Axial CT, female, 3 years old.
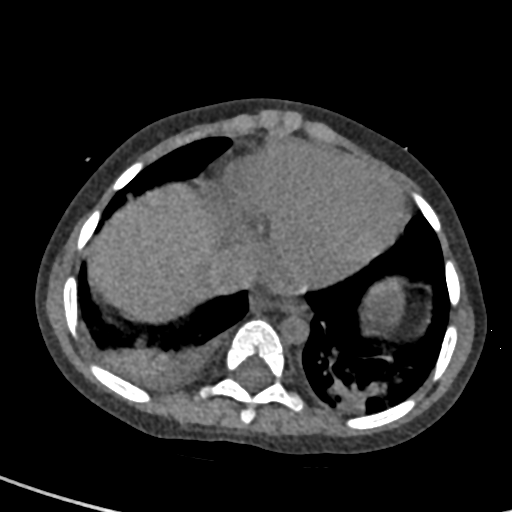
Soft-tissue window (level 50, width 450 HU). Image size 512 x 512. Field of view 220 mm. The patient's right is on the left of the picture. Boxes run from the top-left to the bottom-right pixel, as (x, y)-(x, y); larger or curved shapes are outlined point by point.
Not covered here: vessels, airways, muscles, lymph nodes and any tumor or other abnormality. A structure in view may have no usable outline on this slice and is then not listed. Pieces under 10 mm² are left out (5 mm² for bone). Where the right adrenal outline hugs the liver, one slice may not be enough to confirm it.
Outlined structures:
[{"structure": "vertebral canal", "location": ["(236, 357)-(271, 392)"]},
{"structure": "right lung", "location": ["(80, 273)-(97, 317)", "outline (207, 138) (227, 138) (230, 144) (196, 175) (167, 179) (144, 189) (140, 193) (127, 191) (124, 201) (108, 216) (105, 215) (108, 205) (116, 194) (144, 169) (179, 148)"]},
{"structure": "left lung", "location": ["outline (416, 216) (427, 221) (439, 243) (449, 301) (447, 322) (435, 362) (420, 384) (405, 398) (399, 399) (396, 394) (407, 385) (402, 371) (418, 370) (425, 364) (415, 367) (404, 363) (399, 369) (393, 371) (392, 368) (397, 354) (407, 348) (415, 348) (426, 335) (434, 317) (434, 285) (427, 277) (406, 267) (385, 271) (367, 284) (353, 309) (356, 333) (372, 352) (349, 355) (360, 360) (380, 361) (380, 371) (360, 384) (358, 375) (347, 365) (342, 370) (351, 377) (347, 382) (333, 369) (342, 351) (333, 344) (327, 351) (318, 348) (319, 357) (315, 362) (319, 366) (324, 365) (321, 375) (330, 380) (324, 397) (321, 397) (308, 379) (302, 355) (312, 323) (319, 323) (324, 336) (328, 324) (308, 302) (308, 293) (327, 291) (370, 274) (397, 252) (397, 246) (400, 250) (408, 244) (406, 228)"]},
{"structure": "heart", "location": ["outline (270, 142) (296, 142) (331, 150) (373, 166) (391, 177) (403, 190) (408, 203) (405, 222) (395, 239) (347, 275) (306, 291) (278, 294) (250, 276) (222, 240) (214, 195) (220, 175) (232, 157) (254, 152)"]},
{"structure": "esophagus", "location": ["(276, 298)-(306, 315)"]},
{"structure": "liver", "location": ["outline (172, 186) (190, 186) (207, 191) (217, 236) (251, 285) (205, 297) (171, 319) (146, 320) (128, 313) (98, 291) (91, 276) (90, 255) (101, 232) (122, 210) (143, 196)"]},
{"structure": "stomach", "location": ["(367, 280)-(403, 337)"]},
{"structure": "bone", "location": ["(63, 278)-(76, 334)", "(78, 211)-(98, 248)", "outline (93, 366) (105, 370) (135, 386) (143, 391) (147, 395) (148, 399) (146, 401) (141, 402) (134, 401) (119, 394) (101, 382) (95, 376) (92, 371)", "(114, 163)-(141, 189)", "outline (227, 379) (230, 379) (238, 384) (252, 399) (260, 392) (278, 383) (287, 394) (296, 394) (303, 402) (303, 406) (301, 409) (295, 410) (279, 401) (272, 400) (265, 403) (252, 401) (248, 402) (238, 400) (230, 395) (222, 393) (209, 393) (205, 397) (201, 396) (200, 392) (203, 388) (213, 388) (220, 382)", "outline (258, 320) (266, 323) (273, 330) (281, 346) (283, 364) (279, 376) (272, 371) (264, 358) (257, 353) (247, 355) (232, 369) (228, 366) (228, 353) (232, 348) (233, 341) (239, 330) (249, 322)", "(242, 410)-(253, 422)", "outline (407, 401) (413, 402) (412, 407) (402, 416) (390, 422) (379, 426) (362, 429) (352, 427) (348, 424) (350, 420) (378, 414)", "(414, 195)-(439, 230)", "outline (451, 327) (455, 330) (456, 342) (445, 369) (441, 375) (435, 379) (434, 377) (436, 367) (442, 348) (442, 344) (444, 341) (444, 337) (447, 330)", "(446, 262)-(459, 304)"]},
{"structure": "body surface (skin)", "location": ["outline (248, 98) (275, 98) (312, 104) (385, 136) (412, 154) (431, 173) (455, 210) (479, 277) (485, 307) (485, 338) (477, 363) (454, 403) (430, 426) (406, 441) (360, 454) (288, 455) (236, 443) (155, 437) (132, 427) (85, 397) (64, 376) (46, 346) (36, 313) (36, 281) (40, 263) (62, 215) (91, 174) (127, 139) (162, 118) (201, 106)"]}]